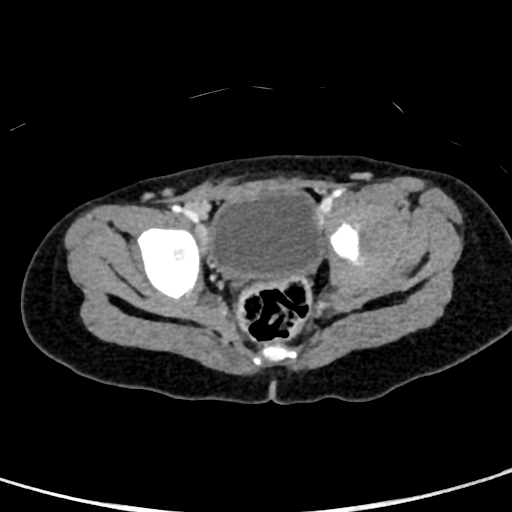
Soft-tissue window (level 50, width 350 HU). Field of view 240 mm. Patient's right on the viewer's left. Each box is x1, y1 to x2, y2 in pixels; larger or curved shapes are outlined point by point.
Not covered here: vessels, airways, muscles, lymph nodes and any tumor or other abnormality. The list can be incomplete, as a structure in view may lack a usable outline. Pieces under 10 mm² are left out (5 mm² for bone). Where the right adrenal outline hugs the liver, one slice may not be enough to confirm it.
Axial CT, 2 y, boy, contrast given.
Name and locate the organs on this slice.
Urinary bladder: outline [286, 193, 302, 193, 311, 201, 321, 236, 321, 253, 316, 264, 304, 272, 271, 277, 246, 277, 221, 269, 210, 249, 211, 230, 219, 211, 239, 198]. Rectum: outline [294, 274, 304, 276, 312, 292, 311, 307, 303, 327, 296, 336, 282, 343, 254, 342, 245, 333, 238, 317, 238, 299, 241, 293, 258, 280]. Bones at outline [152, 228, 183, 230, 195, 242, 198, 251, 197, 275, 192, 287, 177, 298, 155, 287, 146, 273, 138, 239, 145, 231]; x1=264 y1=347 x2=295 y2=359; x1=331 y1=224 x2=358 y2=261. Skin surface at outline [268, 154, 365, 156, 443, 172, 470, 186, 510, 227, 510, 335, 452, 367, 411, 381, 380, 397, 367, 401, 325, 399, 307, 403, 194, 401, 118, 387, 95, 381, 65, 367, 34, 344, 20, 309, 22, 284, 38, 245, 60, 218, 85, 202, 140, 180, 212, 162].